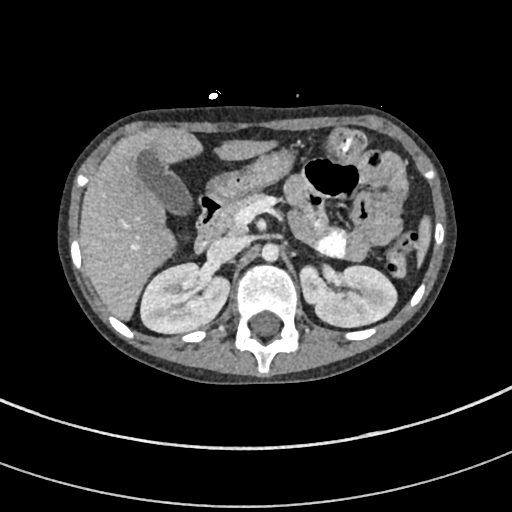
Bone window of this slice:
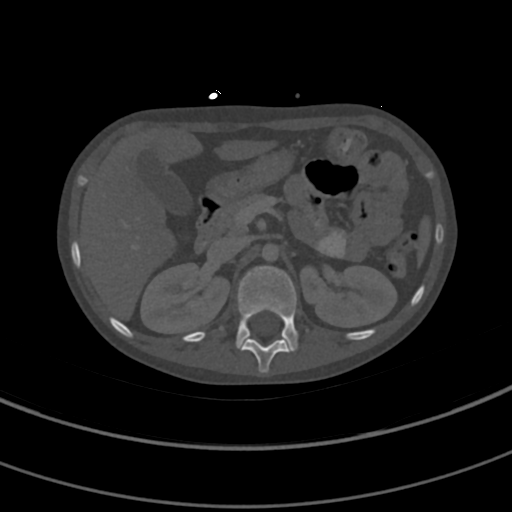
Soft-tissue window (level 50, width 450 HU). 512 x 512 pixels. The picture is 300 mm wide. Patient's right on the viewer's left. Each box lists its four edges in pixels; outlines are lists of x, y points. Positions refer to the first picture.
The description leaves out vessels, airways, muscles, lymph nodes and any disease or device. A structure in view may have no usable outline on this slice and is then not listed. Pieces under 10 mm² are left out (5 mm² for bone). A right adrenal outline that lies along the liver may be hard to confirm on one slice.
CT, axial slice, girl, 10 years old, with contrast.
Anatomy:
The spinal canal is at left=252, top=315, right=278, bottom=336. Liver: outline (153, 128) (184, 130) (198, 140) (201, 152) (169, 163) (153, 147) (142, 146) (133, 156) (135, 176) (163, 209) (165, 227) (175, 238) (177, 249) (151, 272) (131, 316) (123, 320) (106, 307) (86, 272) (80, 246) (82, 205) (92, 176) (113, 146) (125, 136); left=218, top=140, right=277, bottom=160; about 45.4 cm² on this slice. Gallbladder: outline (144, 147) (151, 148) (178, 177) (189, 192) (192, 199) (192, 207) (188, 214) (181, 216) (167, 210) (152, 196) (139, 180) (135, 169) (135, 156) (136, 153); about 7.6 cm² on this slice. Spleen: left=416, top=214, right=431, bottom=263; about 1.7 cm² on this slice. Stomach at outline (275, 152) (290, 152) (293, 154) (294, 160) (288, 172) (274, 183) (231, 200) (221, 199) (209, 189) (209, 182) (214, 177) (227, 172) (244, 170) (260, 157); about 7.7 cm² on this slice. Pancreas at outline (255, 192) (261, 192) (265, 194) (265, 196) (246, 204) (239, 209) (234, 215) (236, 225) (240, 228) (243, 228) (245, 232) (239, 235) (223, 236) (213, 240) (212, 238) (214, 235) (216, 225) (221, 213) (226, 206) (226, 203); about 3.3 cm² on this slice. Duodenum: outline (204, 192) (208, 192) (220, 199) (224, 203) (224, 207) (217, 218) (208, 245) (200, 254) (197, 254) (194, 251) (193, 247) (198, 234) (197, 229) (195, 227) (195, 222) (202, 212) (201, 207) (197, 203) (197, 200) (198, 197); left=287, top=210, right=312, bottom=243; about 5.8 cm² on this slice. Small intestine: outline (373, 149) (396, 153) (407, 173) (409, 195) (401, 208) (401, 233) (386, 245) (371, 247) (361, 262) (329, 257) (312, 247) (314, 237) (308, 217) (301, 209) (287, 203) (283, 183) (290, 175) (299, 173) (304, 162) (311, 158) (326, 156) (348, 160); about 35.0 cm² on this slice. The large intestine is at left=182, top=232, right=189, bottom=241; left=326, top=127, right=367, bottom=159; outline (408, 230) (416, 230) (418, 232) (417, 246) (405, 255) (405, 275) (402, 278) (397, 278) (391, 275) (385, 268) (386, 252) (402, 234); about 7.1 cm² on this slice. The right kidney is at outline (190, 262) (198, 266) (198, 279) (203, 283) (209, 284) (215, 276) (229, 281) (229, 292) (221, 309) (211, 321) (190, 331) (165, 334) (148, 328) (140, 316) (142, 297) (147, 286) (158, 273); about 15.9 cm² on this slice. Left kidney at outline (307, 264) (312, 264) (316, 268) (321, 279) (335, 293) (360, 293) (345, 281) (343, 272) (348, 267) (364, 265) (375, 268) (394, 287) (397, 293) (395, 304) (386, 316) (369, 324) (355, 327) (329, 324) (316, 314) (316, 305) (309, 304) (304, 299) (299, 273); about 14.6 cm² on this slice. Skeleton at left=71, top=241, right=80, bottom=267; left=78, top=175, right=87, bottom=185; left=109, top=317, right=133, bottom=337; left=182, top=331, right=205, bottom=342; outline (259, 266) (272, 266) (282, 270) (291, 280) (296, 296) (293, 322) (297, 332) (297, 347) (293, 351) (276, 353) (266, 372) (259, 371) (258, 361) (251, 351) (241, 350) (236, 346) (238, 326) (242, 317) (238, 309) (239, 284) (249, 271) with a hole (263, 309) (273, 311) (284, 322) (281, 338) (267, 346) (250, 338) (246, 325) (246, 321) (253, 314); left=346, top=329, right=375, bottom=340; left=411, top=285, right=424, bottom=305; left=423, top=170, right=432, bottom=177; left=435, top=224, right=443, bottom=243. Outer skin contour at outline (318, 104) (358, 104) (386, 112) (406, 124) (437, 157) (451, 192) (457, 235) (445, 280) (425, 316) (400, 341) (380, 355) (342, 373) (298, 383) (201, 383) (151, 367) (115, 347) (82, 310) (68, 284) (58, 252) (58, 213) (62, 192) (70, 169) (82, 151) (117, 120) (145, 110) (227, 106) (285, 108).